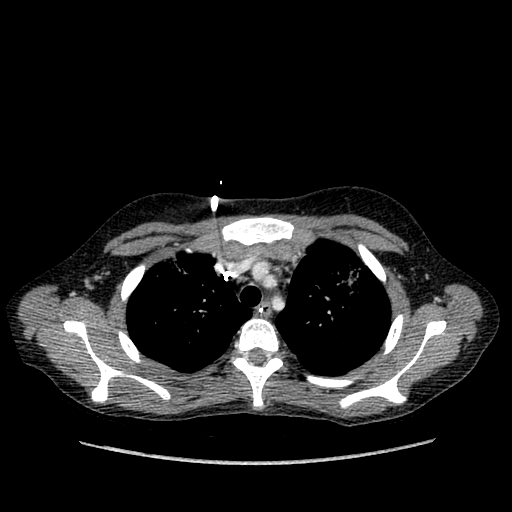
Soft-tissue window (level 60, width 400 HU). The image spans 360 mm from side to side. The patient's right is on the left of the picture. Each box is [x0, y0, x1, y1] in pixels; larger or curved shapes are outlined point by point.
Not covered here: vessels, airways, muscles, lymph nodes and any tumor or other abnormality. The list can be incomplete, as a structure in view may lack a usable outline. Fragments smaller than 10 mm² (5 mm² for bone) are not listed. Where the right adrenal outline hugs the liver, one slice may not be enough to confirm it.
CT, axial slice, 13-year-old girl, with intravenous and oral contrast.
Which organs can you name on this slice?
Right lung, vertebral canal, esophagus and left lung.
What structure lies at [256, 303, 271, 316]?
Esophagus.
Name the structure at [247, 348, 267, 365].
Vertebral canal.
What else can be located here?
- Right lung: outline 181,253 210,256 216,275 230,283 237,295 248,286 255,287 260,293 259,301 251,308 251,316 231,337 225,350 207,365 189,372 175,369 140,351 130,336 127,323 129,299 146,273 160,263 175,266
- Left lung: outline 320,240 343,246 360,262 357,266 349,264 345,276 338,270 335,273 334,283 337,286 346,288 349,296 353,295 358,290 360,273 367,269 383,289 389,304 389,326 378,348 360,364 337,375 322,375 305,367 276,326 276,318 286,306 296,268 308,254 308,249
- Bone: outline 67,320 80,321 84,324 88,337 87,340 92,351 106,365 120,372 123,371 133,376 138,376 152,381 165,389 169,394 169,398 165,399 161,397 158,393 140,381 132,382 128,377 126,378 119,375 114,375 108,380 107,383 107,398 103,401 94,400 91,394 97,386 101,377 99,374 99,368 88,353 87,348 83,343 83,339 75,332 68,332 65,330 63,324; outline 120,332 125,334 134,345 138,353 138,361 134,361 130,358 121,346 119,340; outline 141,266 144,268 144,272 140,280 123,299 121,296 121,288 124,280 133,270; [222, 217, 293, 245]; outline 238,357 243,357 251,365 258,367 264,367 272,358 275,357 279,358 282,362 282,365 265,380 261,391 262,404 260,406 255,406 253,404 252,387 247,376 233,363 233,361; [238, 319, 278, 352]; [309, 376, 349, 387]; outline 442,320 446,323 443,332 430,336 427,339 415,361 397,379 396,387 400,394 405,398 404,400 398,403 390,401 380,395 368,396 361,398 345,407 342,407 340,403 342,399 353,393 377,387 391,379 403,369 413,359 419,350 425,335 427,325 431,321; outline 361,245 377,260 383,268 385,279 383,280 379,278 363,260 359,252 359,247; outline 400,315 402,317 402,327 400,335 393,348 389,352 385,353 386,339 391,325 393,321
- Body surface (skin): outline 337,186 369,188 400,203 438,252 481,284 497,306 497,329 473,368 455,385 419,409 395,419 353,426 322,419 251,413 208,415 178,421 113,417 75,402 22,357 8,318 8,304 12,297 25,284 73,253 128,203 151,194 177,192 211,196 210,206 215,210 219,205 217,197 284,198